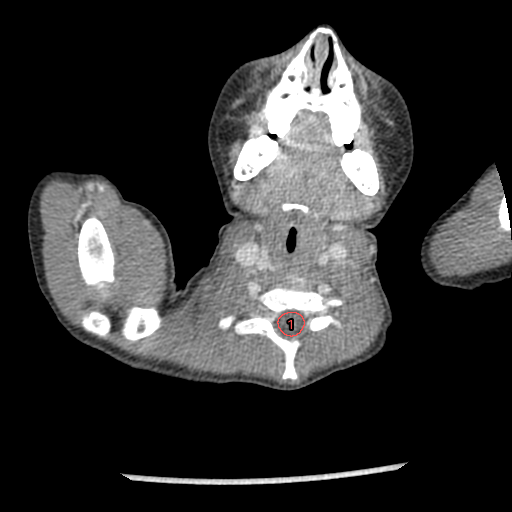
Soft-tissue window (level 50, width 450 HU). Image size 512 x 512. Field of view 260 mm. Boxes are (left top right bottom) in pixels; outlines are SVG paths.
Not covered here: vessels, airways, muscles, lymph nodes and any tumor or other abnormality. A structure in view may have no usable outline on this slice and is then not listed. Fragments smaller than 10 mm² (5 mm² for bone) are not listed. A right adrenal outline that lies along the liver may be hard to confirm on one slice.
Axial CT image, 7-year-old female, IV and oral contrast given.
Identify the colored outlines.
1: spinal canal
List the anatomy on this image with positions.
Spinal canal: outline M287 312H296L300 314L304 320V325L302 329L296 335H286L278 327V318L282 314Z
Esophagus: (286 254 302 270)
Bones: outline M92 217L97 219L103 226L110 243L114 260V279L111 282L104 281L101 287L97 284L86 283L80 269L77 253L78 240L82 226L86 220Z; outline M92 312H97L108 320L109 328L104 335H100L87 329L82 323L84 317L88 316Z; outline M134 307L153 308L160 321L159 326L151 334L136 340H131L124 335L123 330L130 311Z; (220 316 232 328); outline M262 134L278 143V153L268 165L262 168L254 176L247 180L236 179L233 171L243 145L250 138H256Z; outline M253 317L273 318L270 322L274 331L281 338L290 342L296 340L299 343L293 358V367L297 376L295 379L289 377L284 379L282 377L285 370L286 355L284 351L269 337L265 334L260 333H239L236 331L237 324L245 320H249Z; outline M318 29H327L330 32L323 33L319 30L304 56V63L310 64L307 73H311V76L303 90L309 94L316 87L322 96L332 91L329 77L338 65L334 49L336 43L350 73L353 93L360 107L361 125L357 129L359 135L355 134L349 143L341 146L329 140V118L323 111L301 109L290 122L285 139L271 133L266 119L260 117L270 92L280 82L286 68L311 34Z; outline M276 288L313 292L319 294L322 297L323 304L332 299L339 300L341 301V303L339 305H328L323 312L310 311L306 313L303 310L295 308H286L276 312L270 309L260 299L261 296L265 293Z; (282 203 308 212); (309 315 339 331); outline M356 148L370 151L369 153L376 165L379 187L372 196H367L362 193L341 168L340 160L342 156L346 152H351Z; (498 198 509 230)
Skin surface: outline M317 28L330 30L354 57L388 80L403 98L411 122V166L376 234L377 268L390 309L389 330L380 349L357 365L303 387L275 389L249 383L199 382L146 371L118 361L75 338L46 301L34 270L27 221L30 200L39 182L56 172L102 176L156 217L169 239L177 271L182 276L194 273L210 257L225 219L208 146L210 120L224 84L240 66L284 50Z; outline M487 173L497 178L510 206V278L473 288L442 285L428 275L422 264L424 237L434 221Z